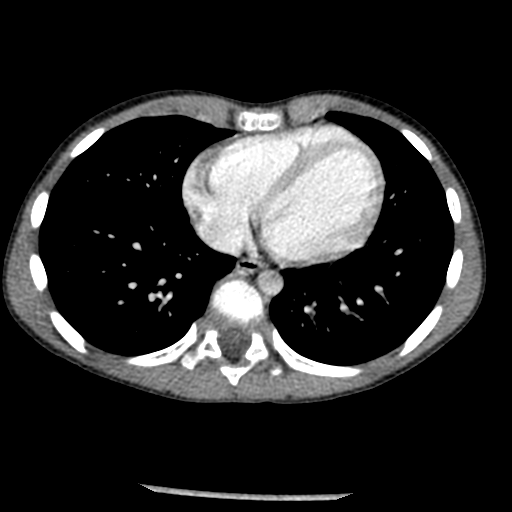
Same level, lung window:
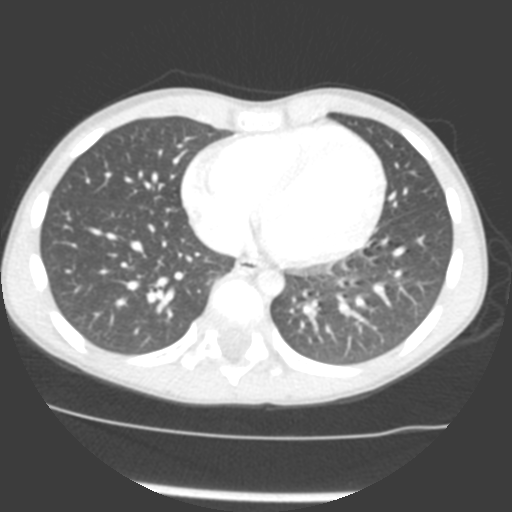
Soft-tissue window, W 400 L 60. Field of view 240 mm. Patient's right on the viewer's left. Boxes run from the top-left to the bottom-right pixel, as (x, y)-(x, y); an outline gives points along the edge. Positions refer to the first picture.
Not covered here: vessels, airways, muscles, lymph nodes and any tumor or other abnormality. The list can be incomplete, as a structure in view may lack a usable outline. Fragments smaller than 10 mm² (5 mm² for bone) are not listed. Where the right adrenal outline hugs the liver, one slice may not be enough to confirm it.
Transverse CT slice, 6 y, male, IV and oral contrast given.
Anatomy:
Right lung at outline (174, 115) (231, 132) (202, 149) (189, 163) (181, 181) (181, 201) (197, 237) (212, 250) (233, 257) (235, 262) (229, 272) (213, 283) (202, 314) (176, 341) (137, 355) (113, 353) (89, 342) (56, 306) (40, 256) (40, 228) (50, 194) (75, 158) (105, 133) (122, 124) (138, 118) with a hole (158, 289) (173, 293) (162, 306) (159, 300) (150, 302) (147, 299) (150, 291). The heart is at outline (317, 122) (328, 122) (345, 129) (364, 143) (379, 163) (384, 179) (383, 194) (365, 241) (341, 257) (298, 266) (277, 265) (259, 257) (233, 255) (207, 244) (194, 230) (182, 198) (183, 180) (194, 159) (208, 147) (235, 135) (286, 131). The spinal canal is at outline (233, 326) (241, 327) (247, 332) (249, 336) (248, 348) (242, 355) (238, 357) (226, 356) (222, 352) (219, 345) (219, 338) (222, 332) (227, 328). Esophagus at (236, 258)-(265, 275). Left lung at outline (330, 112) (372, 118) (398, 131) (431, 166) (445, 194) (453, 225) (453, 247) (445, 281) (430, 311) (399, 345) (382, 355) (350, 365) (324, 363) (300, 354) (283, 339) (269, 313) (272, 299) (284, 287) (284, 271) (328, 266) (362, 248) (382, 209) (386, 180) (378, 157) (357, 135) (328, 119) (326, 116). The skeleton is at (29, 255)-(46, 290); (31, 192)-(47, 227); outline (52, 312) (56, 312) (60, 315) (80, 335) (83, 340) (83, 348) (85, 351) (81, 352) (77, 350) (58, 331) (50, 315); (71, 128)-(103, 156); outline (193, 324) (195, 324) (196, 327) (195, 340) (173, 360) (151, 366) (137, 365) (129, 362) (129, 360) (132, 358) (157, 352) (175, 344) (189, 331); outline (209, 330) (214, 330) (217, 333) (216, 342) (221, 353) (219, 357) (211, 357) (209, 355) (205, 355) (202, 358) (198, 359) (191, 369) (183, 365) (182, 360) (186, 355) (192, 358) (197, 355) (198, 347) (204, 340) (206, 332); outline (236, 280) (244, 282) (249, 287) (251, 287) (258, 294) (261, 300) (261, 313) (250, 318) (246, 322) (232, 318) (231, 316) (220, 311) (214, 305) (215, 294) (221, 286) (227, 282); outline (253, 333) (256, 333) (261, 336) (263, 344) (267, 351) (267, 355) (264, 358) (257, 360) (239, 377) (237, 383) (234, 385) (222, 373) (220, 368) (223, 366) (228, 366) (231, 368) (247, 367) (250, 365) (251, 362) (245, 356) (245, 354) (251, 345); outline (244, 111) (251, 111) (264, 114) (271, 112) (276, 113) (279, 116) (279, 124) (273, 129) (245, 130) (238, 125) (237, 120) (237, 117) (240, 112); outline (274, 330) (277, 332) (280, 338) (287, 346) (304, 358) (321, 364) (354, 368) (359, 371) (351, 376) (332, 377) (310, 374) (295, 369) (288, 364) (274, 347) (272, 336); (272, 369)-(280, 374); outline (438, 306) (441, 307) (441, 313) (435, 325) (413, 349) (401, 355) (400, 353) (404, 348) (408, 338) (430, 313); outline (405, 129) (412, 132) (425, 144) (431, 155) (430, 159) (428, 159) (422, 154) (404, 135) (402, 131); (446, 188)-(461, 222); (447, 249)-(462, 287). Outer skin contour at outline (164, 90) (197, 90) (252, 102) (277, 100) (317, 90) (341, 90) (376, 99) (415, 120) (436, 139) (453, 162) (472, 198) (481, 225) (485, 285) (470, 320) (441, 348) (400, 375) (358, 393) (309, 403) (175, 400) (96, 375) (37, 343) (17, 324) (1, 300) (1, 253) (28, 191) (56, 149) (86, 121) (124, 101).